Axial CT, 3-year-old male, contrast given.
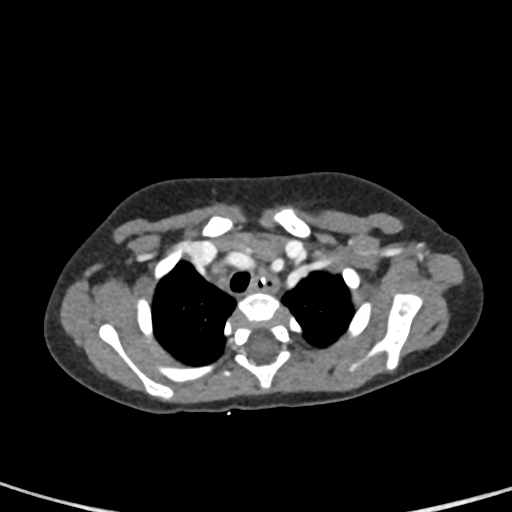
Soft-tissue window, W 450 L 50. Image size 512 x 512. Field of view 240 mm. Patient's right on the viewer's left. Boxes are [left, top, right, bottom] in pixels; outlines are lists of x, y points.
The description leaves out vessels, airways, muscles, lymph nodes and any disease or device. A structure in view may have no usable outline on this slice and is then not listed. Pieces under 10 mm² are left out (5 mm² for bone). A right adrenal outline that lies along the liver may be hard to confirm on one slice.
Anatomy:
| Label | Position |
|---|---|
| Right lung | outline 182,261 190,264 208,284 234,301 234,307 223,325 223,350 218,357 199,365 185,363 167,350 157,339 152,321 156,288 |
| Vertebral canal | outline 259,328 264,328 268,330 273,335 277,343 277,350 275,354 269,360 264,362 255,360 251,356 247,348 247,344 251,335 254,331 |
| Esophagus | outline 260,267 277,276 279,280 279,285 274,292 253,292 250,290 |
| Left lung | outline 313,270 329,270 340,274 351,292 355,307 345,333 325,348 311,347 302,339 299,323 282,302 282,298 |
| Bone | outline 106,324 110,325 116,332 119,343 124,353 131,362 147,378 171,390 172,394 169,397 164,397 161,395 155,395 150,393 146,389 140,377 127,362 109,343 102,339 99,335 99,329; [137, 300, 151, 335]; [155, 250, 181, 277]; outline 203,367 210,367 210,369 198,377 182,381 174,380 160,370 160,368 195,369; [204, 216, 231, 236]; [234, 328, 249, 345]; outline 283,351 288,352 289,355 271,377 268,387 263,387 258,377 236,360 236,356 240,354 243,355 248,362 254,366 268,366 274,363 279,354; outline 258,293 266,294 275,299 278,303 277,308 269,319 250,320 239,307 240,302 248,296; [272, 325, 288, 342]; outline 285,209 290,209 308,227 309,233 306,236 301,237 294,235 274,218 274,216 278,212; [290, 318, 299, 331]; [343, 268, 359, 288]; [350, 303, 370, 335]; outline 397,294 412,294 417,296 421,300 421,304 412,318 407,337 399,351 396,365 393,368 388,368 387,361 389,355 386,350 384,349 371,355 369,354 387,333 389,315 394,297 |
| Body surface (skin) | outline 319,171 354,175 386,188 435,221 464,247 481,278 483,301 471,333 447,358 387,386 342,401 231,412 184,413 153,413 124,405 84,386 57,363 44,333 45,313 52,290 75,250 127,197 146,186 180,178 |